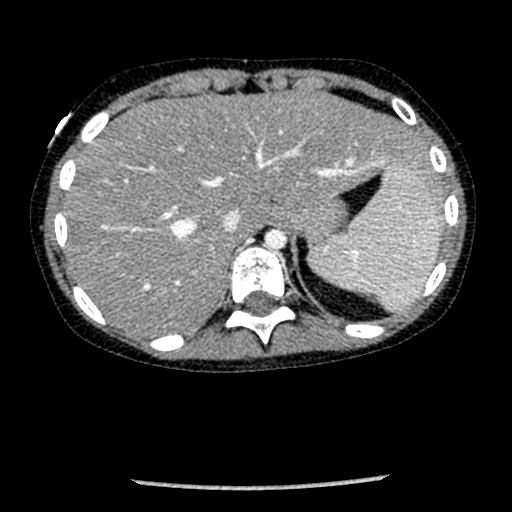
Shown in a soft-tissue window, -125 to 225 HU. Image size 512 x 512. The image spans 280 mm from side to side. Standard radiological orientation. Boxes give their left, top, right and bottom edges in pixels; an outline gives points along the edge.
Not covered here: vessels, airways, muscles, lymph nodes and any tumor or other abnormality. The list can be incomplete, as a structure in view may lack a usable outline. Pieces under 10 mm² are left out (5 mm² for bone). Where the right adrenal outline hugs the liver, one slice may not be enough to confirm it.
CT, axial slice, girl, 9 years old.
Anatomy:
The liver is at outline (286, 90) (323, 92) (385, 114) (412, 130) (423, 141) (441, 183) (443, 235) (441, 237) (438, 209) (427, 183) (407, 164) (392, 160) (368, 179) (301, 207) (280, 200) (270, 202) (260, 217) (232, 241) (219, 298) (197, 325) (180, 332) (143, 334) (113, 323) (83, 290) (70, 260) (68, 199) (74, 171) (84, 151) (115, 118) (145, 102) (172, 97). Spinal canal at outline (254, 292) (264, 292) (271, 298) (271, 309) (267, 314) (263, 316) (253, 315) (248, 311) (246, 307) (246, 301) (248, 297). Esophagus: outline (274, 204) (286, 204) (291, 206) (295, 212) (293, 221) (287, 224) (274, 223) (270, 221) (268, 218) (268, 210). Stomach at outline (328, 198) (339, 198) (343, 200) (348, 207) (348, 218) (341, 226) (325, 238) (317, 242) (312, 242) (296, 224) (296, 215) (299, 210). The spleen is at outline (392, 163) (411, 169) (424, 183) (435, 207) (439, 230) (435, 259) (425, 282) (411, 303) (401, 311) (384, 308) (367, 293) (326, 281) (315, 273) (307, 260) (307, 254) (314, 246) (342, 230) (374, 196) (382, 173). The bones are at left=54, top=214, right=66, bottom=246; outline (70, 160) (73, 162) (75, 168) (73, 171) (69, 187) (67, 189) (64, 189) (59, 184) (59, 176) (63, 166); outline (75, 287) (80, 288) (98, 309) (103, 318) (103, 323) (100, 323) (90, 317) (78, 305) (74, 297); outline (101, 113) (105, 113) (107, 115) (107, 121) (105, 125) (90, 141) (84, 141) (82, 139) (82, 132) (84, 128) (95, 116); outline (168, 335) (180, 336) (183, 343) (178, 348) (172, 350) (159, 350) (151, 345) (151, 343) (154, 340); outline (281, 307) (288, 308) (293, 313) (294, 316) (291, 319) (284, 319) (277, 322) (272, 327) (267, 341) (265, 343) (254, 329) (243, 325) (228, 326) (226, 324) (235, 311) (240, 311) (256, 317) (265, 317); outline (251, 248) (260, 248) (272, 254) (275, 253) (283, 279) (283, 293) (280, 296) (274, 295) (266, 290) (254, 289) (241, 301) (237, 302) (234, 300) (232, 295) (233, 265) (241, 253); outline (352, 324) (374, 325) (380, 327) (382, 331) (376, 336) (369, 338) (353, 336) (347, 333) (346, 331) (346, 327); outline (394, 99) (401, 100) (409, 106) (415, 116) (414, 123) (410, 124) (406, 122) (396, 112) (393, 106); outline (440, 263) (443, 263) (445, 266) (445, 272) (443, 277) (435, 288) (430, 293) (425, 295) (425, 285) (428, 278) (435, 267); left=430, top=147, right=446, bottom=171; left=445, top=196, right=458, bottom=225. Skin surface: outline (198, 57) (362, 60) (400, 77) (440, 116) (463, 152) (475, 191) (475, 229) (469, 260) (457, 295) (440, 319) (410, 339) (374, 353) (307, 367) (243, 373) (181, 371) (135, 362) (88, 343) (66, 324) (42, 276) (30, 233) (32, 190) (52, 135) (64, 116) (111, 76) (145, 64).